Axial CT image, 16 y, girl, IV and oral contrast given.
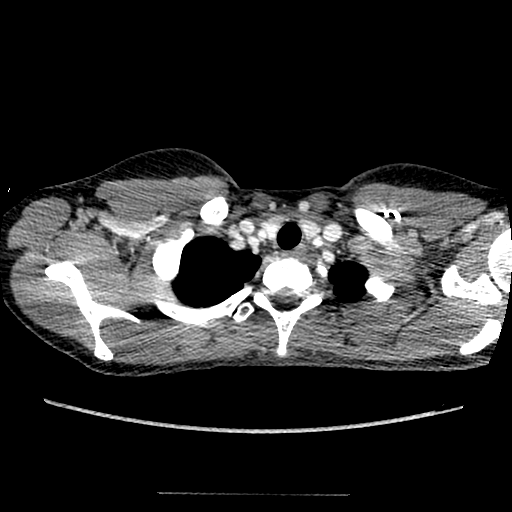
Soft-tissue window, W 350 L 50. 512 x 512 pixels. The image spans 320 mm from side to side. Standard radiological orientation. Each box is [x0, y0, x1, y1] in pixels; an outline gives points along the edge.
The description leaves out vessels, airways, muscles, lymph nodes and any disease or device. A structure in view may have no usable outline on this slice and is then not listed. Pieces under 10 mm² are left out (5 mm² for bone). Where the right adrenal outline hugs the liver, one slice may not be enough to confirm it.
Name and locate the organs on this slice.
Vertebral canal: [273, 288, 297, 305]
Right lung: outline 200,238 220,240 233,252 248,252 259,258 259,264 253,274 243,281 238,289 231,291 220,301 207,305 194,305 182,299 175,287 180,275 184,249
Left lung: [330, 262, 365, 299]
Esophagus: [281, 247, 304, 258]
Right breast: [115, 149, 212, 178]
Bone: outline 64,261 73,262 73,265 82,275 93,301 121,310 139,321 137,322 122,316 108,316 100,321 98,326 99,336 112,353 110,359 100,358 94,353 95,337 89,322 76,303 71,289 63,282 47,278 48,276 45,273 46,268 52,264; outline 187,229 190,229 193,232 193,235 181,250 177,272 172,278 168,280 158,279 159,276 153,268 152,263 152,259 158,244 165,243 172,239 179,239 182,233; outline 246,287 249,287 251,290 240,303 248,303 253,310 245,319 240,321 236,321 234,318 234,315 238,310 237,306 230,315 226,314 212,318 209,319 204,325 200,325 186,323 165,314 155,302 156,300 171,302 178,306 198,310 201,308 215,306; [200, 197, 227, 222]; outline 277,258 280,260 294,259 306,265 311,275 312,283 305,290 307,293 302,291 301,295 295,293 292,288 287,286 274,292 265,293 264,295 275,310 280,313 290,312 297,308 309,295 318,294 321,298 317,305 299,315 285,344 285,353 282,355 277,352 279,335 275,320 265,308 254,301 255,293 263,293 269,289 263,282 264,272 271,261 275,261; [317, 262, 326, 276]; outline 359,208 368,210 383,218 391,228 391,237 384,234 366,231 360,225 356,217 356,210; [365, 276, 393, 301]; outline 453,265 456,266 458,275 464,281 469,283 474,282 483,273 487,275 489,280 501,294 500,300 497,303 493,304 482,304 475,303 477,301 476,299 463,298 454,295 449,296 444,293 441,282 442,277 446,270; outline 488,319 496,319 499,322 500,327 498,329 496,337 481,349 471,353 463,354 460,351 462,344 473,339 480,332; [488, 230, 511, 291]
Body surface (skin): outline 170,147 190,149 207,156 238,183 249,188 288,190 332,186 370,168 404,162 443,170 496,189 510,213 511,282 510,299 491,354 479,367 455,372 224,367 122,378 95,372 50,346 10,310 1,296 2,217 36,190 89,176 141,152